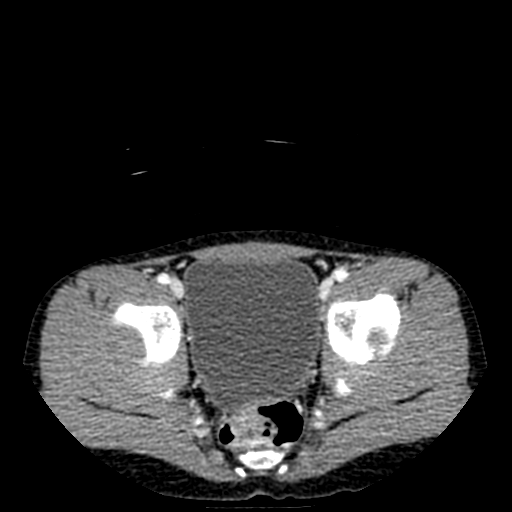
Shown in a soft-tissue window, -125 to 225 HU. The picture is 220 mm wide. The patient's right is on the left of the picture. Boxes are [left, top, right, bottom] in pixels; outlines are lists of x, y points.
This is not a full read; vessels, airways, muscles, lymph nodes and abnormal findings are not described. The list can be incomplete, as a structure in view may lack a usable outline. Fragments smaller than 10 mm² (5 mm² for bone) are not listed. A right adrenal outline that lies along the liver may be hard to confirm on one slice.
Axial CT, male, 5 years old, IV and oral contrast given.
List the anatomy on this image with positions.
Urinary bladder: outline 282,260 306,265 316,279 319,335 313,371 292,390 228,408 219,407 208,395 194,366 186,317 185,272 192,264 202,261 244,264; 31.3 cm². Rectum at outline 276,398 293,403 303,415 303,433 294,445 284,449 234,449 220,442 217,427 231,410; 6.8 cm². Bones: outline 125,303 148,307 166,304 175,312 179,321 180,335 175,353 170,358 160,363 154,361 144,363 147,352 142,334 132,325 117,322 114,316 118,308; [236, 468, 245, 476]; outline 270,450 282,454 282,456 276,463 269,467 252,467 246,464 240,458 240,456 250,451 258,452; [279, 466, 286, 472]; outline 377,294 391,296 399,311 397,332 391,340 393,343 388,351 381,353 383,346 390,340 383,328 372,327 365,339 374,350 372,357 363,364 347,361 330,344 327,328 329,310 334,303 369,300; [337, 379, 349, 393]. Skin surface: outline 244,229 307,230 404,250 443,269 467,295 484,349 480,376 446,426 393,471 357,489 312,499 231,504 175,497 132,479 101,459 64,425 42,396 26,363 26,340 38,304 58,280 102,258 199,234.